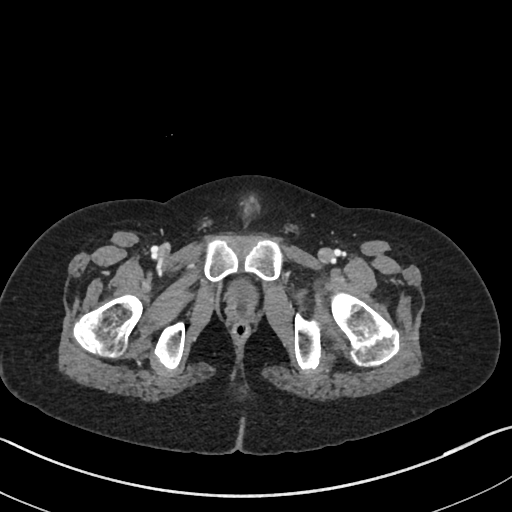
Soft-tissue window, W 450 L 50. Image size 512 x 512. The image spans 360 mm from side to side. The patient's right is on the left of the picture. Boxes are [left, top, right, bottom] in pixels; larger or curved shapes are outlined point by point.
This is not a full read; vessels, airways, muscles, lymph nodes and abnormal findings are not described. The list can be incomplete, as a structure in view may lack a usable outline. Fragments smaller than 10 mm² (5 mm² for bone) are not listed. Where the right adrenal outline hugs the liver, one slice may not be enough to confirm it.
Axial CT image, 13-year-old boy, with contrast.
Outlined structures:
Urinary bladder at [225, 278, 259, 321]. The rectum is at [230, 322, 250, 344]. The right proximal femur is at outline 126,295 135,297 141,303 142,310 129,332 124,351 118,356 106,357 96,355 85,349 74,336 74,327 77,321 84,315. The left proximal femur is at outline 345,293 358,299 396,330 399,339 398,348 386,361 376,365 361,366 351,357 352,342 336,323 330,310 331,296. Other bones: [154, 322, 184, 369]; [204, 240, 237, 281]; [245, 240, 281, 280]; [294, 314, 320, 369]. Skin surface: outline 244,175 276,178 349,208 373,208 402,214 432,226 453,241 479,274 497,314 499,353 485,382 462,400 383,433 317,451 268,457 238,452 217,456 184,455 121,443 56,421 16,397 1,383 1,288 31,245 48,228 65,216 93,204 130,199 167,200 214,180.